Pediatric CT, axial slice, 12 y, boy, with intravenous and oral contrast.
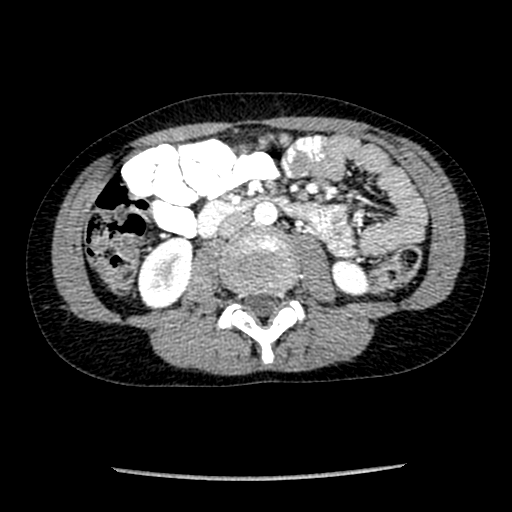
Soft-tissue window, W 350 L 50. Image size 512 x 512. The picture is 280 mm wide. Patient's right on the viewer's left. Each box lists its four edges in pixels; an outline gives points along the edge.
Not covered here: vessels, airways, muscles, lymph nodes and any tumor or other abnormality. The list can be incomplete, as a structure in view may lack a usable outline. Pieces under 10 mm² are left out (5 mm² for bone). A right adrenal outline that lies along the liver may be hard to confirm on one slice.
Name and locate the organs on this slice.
Large intestine: outline (113, 176) (118, 176) (130, 192) (152, 204) (147, 215) (148, 225) (140, 246) (135, 277) (125, 295) (113, 292) (101, 281) (83, 247) (88, 213); outline (271, 133) (286, 134) (291, 138) (291, 141) (284, 148) (282, 148) (274, 142) (271, 142) (264, 149) (258, 149) (254, 147) (246, 152) (238, 152) (236, 149) (239, 145) (254, 143) (261, 136); left=369, top=244, right=422, bottom=293
Small intestine: outline (207, 139) (221, 142) (236, 156) (265, 152) (280, 176) (251, 179) (211, 199) (203, 194) (190, 204) (195, 216) (193, 237) (160, 228) (153, 211) (157, 198) (130, 188) (121, 169) (133, 157) (158, 144) (182, 147); outline (316, 134) (344, 134) (363, 145) (372, 143) (382, 149) (393, 163) (401, 166) (425, 203) (425, 238) (382, 254) (344, 258) (328, 250) (309, 222) (290, 216) (288, 207) (295, 201) (319, 205) (346, 204) (346, 218) (357, 239) (368, 225) (397, 215) (388, 193) (377, 183) (378, 175) (364, 170) (351, 159) (347, 160) (339, 181) (316, 176) (288, 177) (281, 165) (285, 152) (296, 140)
Right kidney: outline (172, 238) (182, 238) (191, 244) (192, 255) (189, 277) (183, 291) (173, 302) (163, 307) (150, 307) (143, 302) (140, 294) (140, 270) (146, 258) (158, 246)
Duodenum: outline (259, 196) (270, 198) (282, 196) (288, 199) (288, 204) (284, 209) (272, 201) (259, 200) (248, 210) (232, 212) (227, 215) (221, 221) (216, 232) (212, 236) (205, 239) (202, 238) (198, 233) (197, 221) (200, 212) (206, 203) (212, 200) (218, 200) (227, 204) (235, 205)
Left kidney: left=332, top=261, right=368, bottom=295
Skeleton: outline (291, 301) (298, 302) (302, 309) (303, 317) (297, 319) (270, 343) (273, 357) (268, 363) (265, 363) (262, 359) (262, 347) (257, 340) (233, 324) (223, 328) (218, 325) (226, 308) (232, 304) (238, 304) (240, 306) (239, 309) (250, 316) (259, 327) (262, 329) (268, 329) (278, 312) (291, 306); left=258, top=235, right=277, bottom=251
Outer skin contour: outline (224, 92) (297, 92) (351, 102) (414, 128) (438, 144) (461, 167) (474, 186) (485, 213) (489, 231) (489, 268) (475, 316) (449, 350) (415, 369) (381, 377) (225, 387) (142, 387) (92, 377) (68, 364) (51, 348) (34, 316) (26, 282) (25, 259) (32, 221) (52, 183) (81, 151) (120, 126) (183, 99)